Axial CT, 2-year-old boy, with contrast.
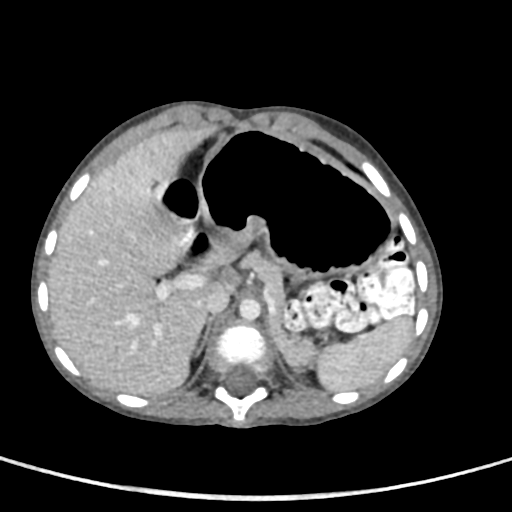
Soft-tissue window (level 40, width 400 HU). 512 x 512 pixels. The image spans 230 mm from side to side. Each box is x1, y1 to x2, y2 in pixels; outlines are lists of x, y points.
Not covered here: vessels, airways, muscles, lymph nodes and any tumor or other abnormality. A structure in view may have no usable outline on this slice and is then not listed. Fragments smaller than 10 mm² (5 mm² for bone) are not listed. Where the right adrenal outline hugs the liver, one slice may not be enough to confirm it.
Structures:
[{"structure": "liver", "location": ["outline [214, 124, 219, 127, 151, 190, 152, 199, 161, 210, 171, 218, 188, 221, 194, 227, 181, 247, 176, 263, 166, 272, 154, 275, 152, 285, 159, 300, 177, 291, 199, 289, 206, 281, 224, 284, 225, 292, 223, 295, 210, 293, 205, 296, 205, 321, 193, 346, 187, 373, 178, 386, 149, 396, 105, 389, 74, 365, 53, 328, 48, 270, 62, 227, 93, 179, 128, 147, 153, 134]"], "area": "58.7 cm²"},
{"structure": "large intestine", "location": ["x1=152 y1=174 x2=200 y2=221", "outline [396, 232, 403, 234, 409, 255, 408, 267, 414, 273, 413, 316, 394, 315, 357, 333, 333, 328, 292, 332, 284, 328, 286, 299, 296, 298, 300, 290, 312, 282, 367, 266]"], "area": "18.7 cm²"},
{"structure": "duodenum", "location": ["x1=180 y1=227 x2=238 y2=269"], "area": "3.3 cm²"},
{"structure": "right adrenal gland", "location": ["outline [209, 315, 213, 316, 211, 328, 201, 352, 198, 356, 196, 356, 195, 353, 202, 343, 206, 332]"]},
{"structure": "stomach", "location": ["outline [242, 128, 273, 130, 305, 142, 337, 160, 378, 193, 391, 215, 393, 232, 370, 262, 349, 271, 309, 277, 271, 258, 262, 234, 245, 249, 238, 249, 208, 228, 200, 196, 202, 169, 216, 148, 230, 134]"], "area": "40.6 cm²"},
{"structure": "spinal canal", "location": ["x1=224 y1=365 x2=256 y2=396"]},
{"structure": "pancreas", "location": ["outline [253, 250, 263, 253, 281, 270, 283, 278, 281, 327, 286, 332, 306, 340, 316, 347, 315, 359, 309, 369, 291, 367, 282, 357, 272, 340, 267, 320, 274, 311, 274, 302, 252, 269, 238, 267, 238, 263]"], "area": "5.5 cm²"},
{"structure": "small intestine", "location": ["x1=250 y1=236 x2=265 y2=251", "x1=283 y1=268 x2=310 y2=294"], "area": "1.1 cm²"},
{"structure": "spleen", "location": ["outline [399, 316, 409, 316, 412, 319, 414, 332, 401, 356, 388, 371, 373, 382, 353, 390, 331, 390, 321, 383, 316, 365, 320, 352, 325, 347, 358, 340, 385, 321]"], "area": "8.9 cm²"},
{"structure": "bones", "location": ["x1=38 y1=284 x2=47 y2=308", "x1=46 y1=232 x2=55 y2=252", "x1=56 y1=349 x2=76 y2=373", "x1=71 y1=176 x2=88 y2=198", "x1=119 y1=395 x2=145 y2=407", "outline [220, 388, 223, 389, 230, 396, 237, 399, 243, 399, 260, 388, 264, 390, 265, 395, 261, 399, 254, 402, 240, 419, 237, 419, 234, 416, 231, 408, 225, 402, 217, 397, 216, 392]", "x1=220 y1=326 x2=262 y2=361", "x1=335 y1=392 x2=356 y2=403", "x1=363 y1=164 x2=388 y2=194", "x1=386 y1=360 x2=405 y2=380", "x1=400 y1=216 x2=415 y2=241", "x1=416 y1=263 x2=427 y2=289", "x1=416 y1=310 x2=427 y2=332"]},
{"structure": "skin surface", "location": ["outline [182, 101, 212, 102, 239, 108, 287, 106, 325, 115, 364, 138, 398, 178, 419, 212, 435, 249, 442, 299, 437, 327, 425, 355, 411, 375, 391, 393, 360, 411, 312, 425, 247, 429, 172, 425, 113, 411, 81, 393, 55, 367, 38, 333, 31, 302, 34, 253, 47, 215, 74, 169, 104, 136, 146, 110]"]}]